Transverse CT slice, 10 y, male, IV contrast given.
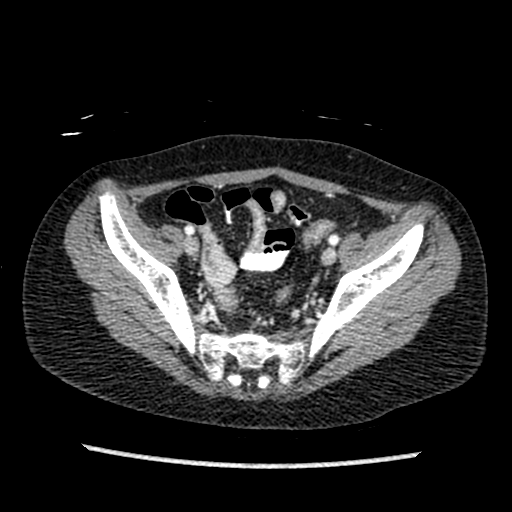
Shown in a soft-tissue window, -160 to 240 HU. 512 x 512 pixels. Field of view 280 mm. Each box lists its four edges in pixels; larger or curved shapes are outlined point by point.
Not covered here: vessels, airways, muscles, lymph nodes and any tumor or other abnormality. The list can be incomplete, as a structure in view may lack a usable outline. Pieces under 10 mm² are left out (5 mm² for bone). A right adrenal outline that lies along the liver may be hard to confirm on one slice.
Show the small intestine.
Outline (198, 184) (208, 186) (216, 193) (215, 198) (205, 207) (205, 214) (212, 229) (222, 240) (237, 266) (231, 281) (221, 287) (209, 285) (204, 277) (201, 261) (202, 240) (198, 231) (188, 223) (172, 220) (162, 209) (165, 197) (172, 190); outline (258, 184) (274, 186) (281, 190) (286, 198) (285, 206) (280, 211) (268, 212) (265, 215) (266, 226) (269, 229) (291, 226) (297, 233) (293, 250) (279, 268) (270, 272) (251, 271) (240, 267) (242, 254) (253, 229) (252, 214) (245, 204) (238, 205) (231, 211) (232, 221) (227, 223) (219, 199) (220, 193) (228, 188); left=287, top=203, right=310, bottom=225.
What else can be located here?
Large intestine: left=212, top=285, right=239, bottom=313; left=275, top=286, right=291, bottom=303; outline (318, 219) (333, 220) (337, 223) (337, 226) (326, 234) (320, 243) (316, 244) (311, 249) (308, 250) (303, 245) (302, 235) (305, 229) (312, 222)
Bones: outline (106, 194) (114, 197) (119, 214) (136, 242) (175, 274) (193, 327) (192, 353) (178, 338) (143, 284) (112, 253) (101, 218) (100, 197); outline (202, 334) (226, 338) (232, 338) (242, 334) (253, 334) (261, 336) (269, 343) (275, 345) (290, 345) (300, 342) (303, 346) (303, 351) (298, 348) (292, 348) (288, 351) (289, 355) (285, 358) (285, 361) (275, 353) (266, 357) (261, 364) (242, 367) (238, 362) (238, 358) (227, 350) (223, 353) (224, 364) (221, 379) (216, 383) (210, 378) (209, 371) (212, 369) (212, 363) (215, 360) (213, 356) (209, 352) (202, 353) (198, 348); left=228, top=376, right=240, bottom=385; left=258, top=377, right=267, bottom=387; left=280, top=365, right=292, bottom=383; outline (417, 224) (423, 229) (422, 238) (406, 270) (371, 299) (350, 321) (335, 329) (310, 356) (312, 338) (321, 319) (318, 314) (323, 315) (327, 311) (340, 279) (348, 272) (378, 258)
Skin surface: outline (222, 134) (336, 142) (424, 176) (447, 189) (470, 217) (485, 261) (487, 340) (483, 359) (475, 373) (451, 391) (371, 421) (314, 431) (273, 431) (220, 428) (141, 413) (84, 393) (47, 372) (28, 347) (21, 296) (30, 245) (48, 208) (72, 181) (98, 164)